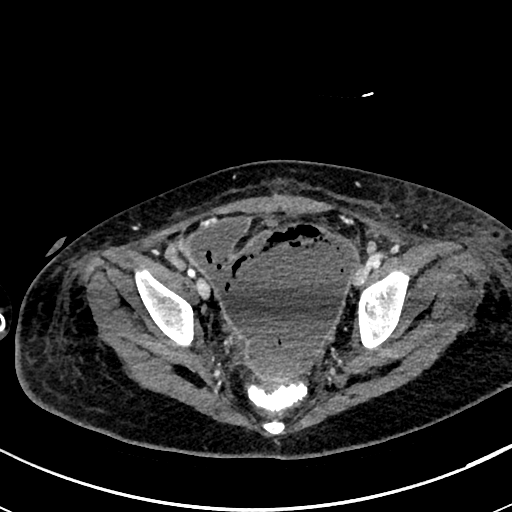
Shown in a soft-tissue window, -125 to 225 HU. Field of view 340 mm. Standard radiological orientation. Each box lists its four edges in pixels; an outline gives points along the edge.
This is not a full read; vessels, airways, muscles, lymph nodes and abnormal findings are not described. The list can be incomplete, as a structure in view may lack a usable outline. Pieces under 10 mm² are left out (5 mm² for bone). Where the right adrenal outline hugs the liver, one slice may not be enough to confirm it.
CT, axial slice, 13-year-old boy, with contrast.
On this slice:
Small intestine: outline (264, 231) (267, 231) (267, 233) (242, 251) (251, 240). Rectum: left=246, top=378, right=308, bottom=417; about 8.2 cm² on this slice. Skeleton at outline (143, 270) (146, 270) (154, 279) (186, 301) (191, 307) (193, 314) (193, 337) (187, 345) (179, 344) (165, 334) (150, 315) (136, 283) (136, 273); left=264, top=421, right=283, bottom=433; outline (394, 271) (400, 271) (408, 277) (397, 323) (391, 333) (381, 343) (375, 347) (368, 348) (362, 342) (359, 329) (358, 309) (360, 298) (367, 288). Outer skin contour: outline (273, 159) (335, 164) (406, 180) (468, 202) (510, 226) (511, 388) (409, 435) (365, 449) (298, 461) (216, 459) (145, 449) (75, 425) (44, 410) (29, 398) (16, 374) (9, 320) (56, 246) (76, 238) (118, 212) (196, 178) (240, 164).